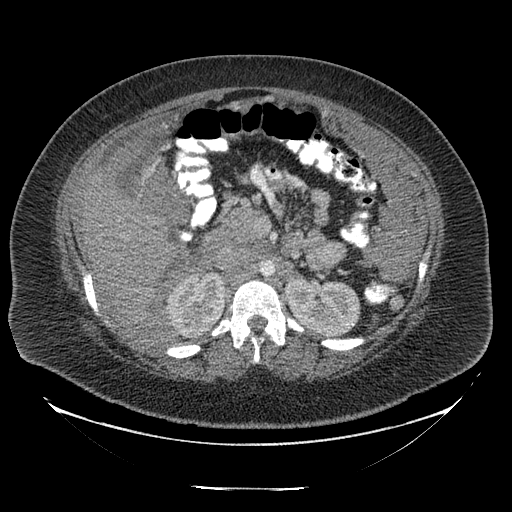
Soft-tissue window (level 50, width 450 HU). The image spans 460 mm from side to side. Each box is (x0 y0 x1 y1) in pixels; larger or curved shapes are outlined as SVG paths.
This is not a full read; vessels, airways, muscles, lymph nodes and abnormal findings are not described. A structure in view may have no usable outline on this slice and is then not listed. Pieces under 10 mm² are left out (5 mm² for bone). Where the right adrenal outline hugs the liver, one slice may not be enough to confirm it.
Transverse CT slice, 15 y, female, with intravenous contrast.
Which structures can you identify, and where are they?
[{"structure": "spinal canal", "location": ["(247 315 267 332)"]},
{"structure": "liver", "location": ["outline M99 168L105 169L137 205L164 226L175 246L174 257L166 266L153 294L151 323H129L113 309L87 251L81 227L83 184L89 172Z"], "area": "73.1 cm²"},
{"structure": "spleen", "location": ["(389 295 403 310)"], "area": "1.6 cm²"},
{"structure": "pancreas", "location": ["(227 206 264 238)"], "area": "6.2 cm²"},
{"structure": "duodenum", "location": ["outline M224 222L228 223L234 235L239 240H267L271 246L269 254L259 259H248L241 247L232 244L221 245L210 251L205 252L201 246V237L203 233Z"], "area": "10.3 cm²"},
{"structure": "small intestine", "location": ["outline M269 152L275 154L281 165L287 166L329 194L330 202L326 208L329 221L322 229L330 238L340 241L346 247L345 257L334 268L321 274L315 273L309 269L301 251L293 250L285 254L280 250V240L287 232L296 228L305 231L309 228L312 205L305 196L295 191H282L279 196L286 213L280 217L269 208L259 190L239 184L241 172Z"], "area": "39.7 cm²"},
{"structure": "large intestine", "location": ["outline M262 101L307 106L315 110L321 132L357 155L368 174L379 183L377 201L371 210L368 247L355 249L339 238L338 230L354 206L353 197L346 187L337 185L331 176L313 166L300 165L299 159L283 144L253 134L236 135L228 140L226 151L208 155L215 209L189 242L177 238L178 230L190 217V203L176 184L173 168V133L184 114L195 106L243 110L249 104Z", "(363 280 399 304)"], "area": "102.9 cm²"},
{"structure": "right kidney", "location": ["outline M209 271L217 272L223 280L225 287L224 307L216 322L206 332L197 337H188L172 324L167 312V298L177 283L187 275L191 273L203 274Z"], "area": "24.4 cm²"},
{"structure": "left kidney", "location": ["outline M294 278H301L317 286L332 281L346 284L352 288L358 297L360 306L358 318L352 328L344 334L329 336L301 323L291 311L286 293L287 283Z"], "area": "26.5 cm²"},
{"structure": "bones", "location": ["outline M89 274L92 280V287L94 290L97 311L91 305L86 295L84 279Z", "(167 344 200 358)", "outline M252 281L269 285L278 296L280 310L283 315L295 321L303 330L294 329L286 321L284 343L279 345L265 330L268 320L263 315L255 313L246 322L250 333L239 347H235L233 336L229 329L213 335V330L220 325L221 321L226 319L229 321L232 317L231 306L235 293L242 285Z", "(252 337 259 361)", "(322 338 362 350)", "(419 263 426 278)"]},
{"structure": "skin surface", "location": ["outline M222 54L302 56L351 68L401 93L440 129L472 177L487 222L493 325L488 346L471 369L393 407L352 421L302 429H215L140 415L91 395L29 363L21 355L9 322L12 292L9 237L22 187L48 141L77 108L116 82L169 62Z"]}]